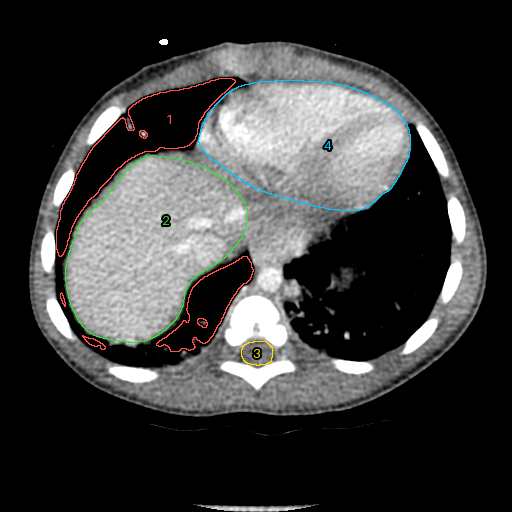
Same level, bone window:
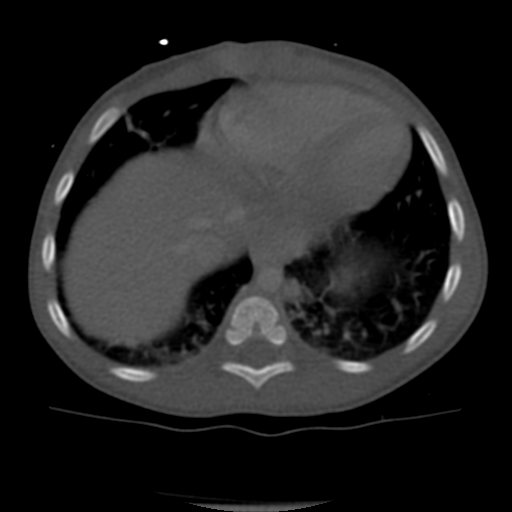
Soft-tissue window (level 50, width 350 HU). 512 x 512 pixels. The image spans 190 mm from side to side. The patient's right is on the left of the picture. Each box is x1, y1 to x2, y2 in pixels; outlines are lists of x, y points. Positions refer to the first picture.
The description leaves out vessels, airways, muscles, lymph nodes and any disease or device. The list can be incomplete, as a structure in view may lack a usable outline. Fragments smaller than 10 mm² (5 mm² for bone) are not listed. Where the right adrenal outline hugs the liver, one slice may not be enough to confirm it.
Transverse CT slice, male, younger than 2 years, with intravenous and oral contrast.
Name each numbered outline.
1: right lung
2: liver
3: spinal canal
4: heart
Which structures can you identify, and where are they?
| Label | Position |
|---|---|
| Right lung | outline [218, 78, 232, 78, 235, 82, 204, 113, 195, 139, 184, 147, 145, 151, 119, 167, 80, 212, 71, 228, 66, 248, 59, 256, 56, 229, 60, 210, 92, 147, 122, 117, 127, 128, 132, 130, 128, 109, 142, 98]; x1=82 y1=335 x2=105 y2=349; outline [242, 256, 247, 256, 251, 262, 253, 269, 251, 277, 231, 299, 209, 340, 202, 343, 194, 337, 192, 341, 195, 347, 190, 350, 182, 348, 179, 351, 170, 351, 164, 344, 156, 345, 183, 320, 188, 321, 189, 315, 186, 308, 192, 287, 204, 276] |
| Liver | outline [149, 155, 186, 160, 224, 178, 245, 203, 247, 223, 233, 249, 192, 279, 178, 316, 165, 330, 137, 342, 99, 337, 81, 325, 71, 307, 65, 281, 68, 253, 84, 216, 106, 196, 132, 164] |
| Heart | outline [274, 80, 342, 84, 393, 107, 409, 129, 410, 150, 392, 187, 362, 209, 329, 209, 257, 189, 211, 159, 198, 142, 201, 126, 210, 110, 238, 86] |
| Spinal canal | x1=241 y1=341 x2=273 y2=365 |
| Esophagus | outline [270, 222, 282, 223, 289, 227, 293, 232, 294, 246, 292, 253, 287, 260, 279, 265, 261, 264, 252, 257, 249, 250, 250, 242, 256, 230, 261, 225] |
| Left lung | outline [412, 130, 429, 155, 446, 202, 451, 233, 449, 264, 443, 283, 426, 318, 399, 345, 361, 360, 332, 355, 305, 341, 295, 329, 293, 321, 304, 314, 301, 304, 305, 292, 294, 278, 285, 275, 284, 268, 293, 260, 307, 255, 312, 248, 329, 241, 337, 230, 347, 227, 353, 216, 369, 209, 395, 185, 410, 157] with a hole [349, 261, 356, 264, 359, 273, 352, 288, 344, 294, 329, 290, 331, 274] |
| Skeleton | x1=41 y1=233 x2=54 y2=270; x1=47 y1=298 x2=71 y2=337; x1=53 y1=170 x2=73 y2=204; x1=88 y1=107 x2=120 y2=143; x1=110 y1=367 x2=155 y2=382; outline [280, 361, 290, 362, 293, 366, 293, 369, 291, 371, 285, 371, 270, 377, 258, 388, 256, 388, 241, 376, 226, 371, 222, 368, 222, 365, 226, 362, 234, 362, 248, 365, 258, 369, 266, 365]; outline [253, 295, 259, 295, 269, 300, 276, 309, 278, 313, 278, 320, 276, 322, 282, 325, 286, 332, 285, 341, 282, 344, 277, 346, 263, 336, 254, 339, 246, 338, 237, 345, 230, 344, 226, 339, 225, 333, 226, 330, 231, 327, 230, 321, 234, 308, 241, 300]; x1=337 y1=361 x2=370 y2=373; x1=404 y1=319 x2=436 y2=353; x1=418 y1=125 x2=447 y2=175; x1=442 y1=262 x2=462 y2=301; x1=448 y1=198 x2=465 y2=241 |
| Outer skin contour | outline [259, 41, 304, 44, 361, 60, 396, 78, 421, 102, 455, 157, 479, 220, 486, 255, 481, 301, 463, 334, 436, 361, 381, 397, 351, 409, 299, 417, 259, 414, 191, 417, 147, 409, 110, 395, 83, 379, 59, 356, 38, 325, 30, 297, 29, 261, 44, 194, 60, 156, 82, 119, 100, 98, 123, 80, 172, 56, 216, 44] |